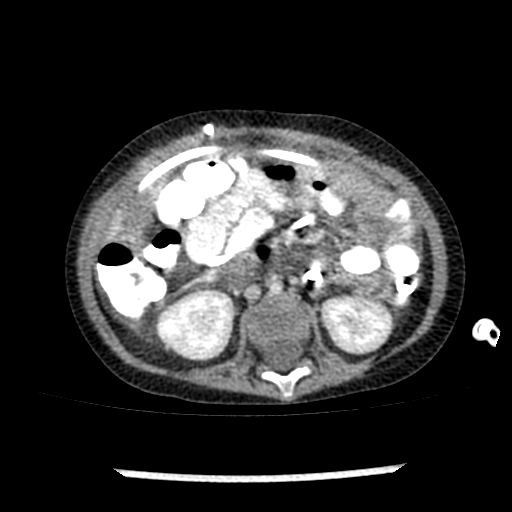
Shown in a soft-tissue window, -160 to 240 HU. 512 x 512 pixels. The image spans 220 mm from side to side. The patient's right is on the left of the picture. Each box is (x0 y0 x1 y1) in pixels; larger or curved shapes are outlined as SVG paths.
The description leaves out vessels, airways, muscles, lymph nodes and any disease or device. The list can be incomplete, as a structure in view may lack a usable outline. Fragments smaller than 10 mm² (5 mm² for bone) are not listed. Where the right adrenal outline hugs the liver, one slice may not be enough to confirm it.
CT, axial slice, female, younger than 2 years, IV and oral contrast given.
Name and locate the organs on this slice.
Large intestine: outline M144 182H152L159 187L154 204L159 221L142 252L145 261L163 277L165 293L149 314L139 321H132L110 303L97 276L94 258L100 244L119 232L123 223L122 204Z; outline M261 243L277 246L303 254L306 256V260L302 265L290 262L269 265L260 272L254 274L237 275L230 272V266L238 256L250 251L256 244Z; (352 280 393 301)
Liver: (108 208 122 236)
Small intestine: outline M243 143L272 144L338 158L395 188L410 203L419 221L422 267L410 275H353L339 265L330 235L324 227L283 225L268 238L255 241L249 249L237 254L220 283L192 290L165 308L157 309L166 296L168 282L148 262L144 249L160 223L156 203L162 190L188 164L222 148Z
Right kidney: outline M203 290H215L230 298L233 307L231 331L218 354L207 359H190L176 352L159 338L157 320L164 311L185 296Z
Spinal canal: (264 336 301 370)
Left kidney: outline M342 293L377 302L391 314L392 325L389 335L375 350L359 354L349 353L337 347L328 335L321 317V306L324 301Z
Skeleton: outline M303 367H306L309 370V372L302 375L294 382L292 385L291 394L283 393V390L275 382L262 377V374L267 371L273 372L280 376H287L297 368Z
Outer skin contour: outline M212 110L326 116L350 122L393 147L432 186L445 203L459 235L464 283L461 304L449 334L421 366L385 385L323 399L288 404H242L229 400L191 399L146 389L115 373L90 346L72 312L65 276L66 245L82 198L98 173L138 137L169 120Z